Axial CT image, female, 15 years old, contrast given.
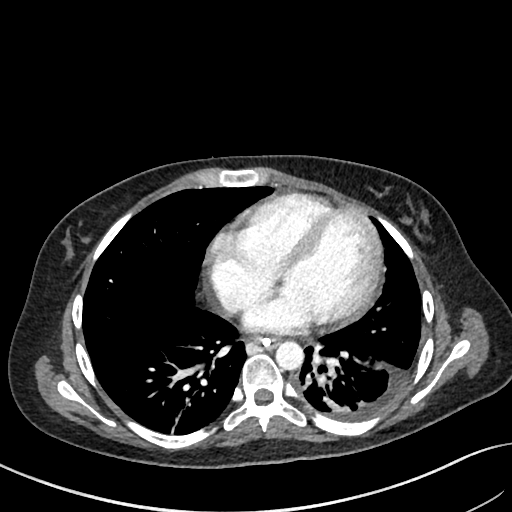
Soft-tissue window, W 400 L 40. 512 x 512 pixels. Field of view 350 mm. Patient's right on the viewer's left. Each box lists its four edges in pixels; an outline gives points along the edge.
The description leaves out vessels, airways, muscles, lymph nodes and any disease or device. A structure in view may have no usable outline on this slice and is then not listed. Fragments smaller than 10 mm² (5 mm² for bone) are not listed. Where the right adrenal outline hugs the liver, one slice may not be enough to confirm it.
Anatomy:
Spinal canal at left=254, top=388, right=273, bottom=406. Right lung at outline (252, 186) (262, 186) (265, 195) (240, 212) (211, 240) (195, 291) (197, 300) (206, 309) (228, 321) (238, 331) (246, 354) (238, 382) (225, 408) (207, 425) (184, 434) (150, 429) (127, 415) (108, 396) (94, 372) (82, 331) (83, 297) (92, 268) (125, 224) (156, 200) (183, 189) with a hole (226, 345) (229, 348) (227, 353) (218, 357) (216, 354). The left lung is at outline (309, 347) (313, 349) (311, 360) (312, 368) (311, 371) (304, 378) (301, 379) (300, 371) (305, 358) (305, 350); outline (375, 222) (399, 245) (413, 267) (422, 311) (419, 345) (411, 365) (394, 371) (385, 391) (376, 399) (361, 402) (355, 409) (329, 400) (328, 409) (322, 411) (309, 403) (304, 392) (313, 382) (322, 385) (332, 377) (338, 362) (320, 354) (318, 340) (359, 319) (373, 305) (384, 280) (383, 248); left=320, top=366, right=326, bottom=371. Heart at outline (283, 192) (318, 194) (352, 206) (369, 219) (381, 243) (384, 276) (377, 297) (360, 316) (334, 331) (309, 337) (251, 332) (220, 314) (206, 294) (204, 266) (213, 239) (249, 206). Esophagus at left=254, top=333, right=281, bottom=354. The right breast is at left=59, top=217, right=93, bottom=264. Left breast at outline (365, 182) (404, 186) (421, 197) (433, 212) (433, 241) (424, 243) (414, 236) (368, 193) (364, 186). Skeleton: outline (61, 381) (66, 382) (88, 406) (103, 418) (112, 421) (115, 425) (108, 425) (86, 405) (76, 400) (64, 397) (58, 391) (58, 383); left=72, top=296, right=81, bottom=327; outline (77, 344) (79, 344) (83, 348) (89, 360) (93, 372) (94, 385) (87, 379) (81, 370) (76, 355); outline (128, 214) (129, 217) (125, 223) (98, 256) (94, 258) (95, 251) (105, 235) (119, 220); outline (130, 422) (137, 424) (152, 432) (167, 436) (184, 436) (200, 430) (206, 433) (207, 435) (199, 441) (186, 446) (177, 448) (167, 448) (149, 441) (139, 435) (129, 426) (128, 424); left=220, top=170, right=257, bottom=186; outline (258, 354) (267, 356) (280, 371) (279, 374) (283, 383) (281, 397) (304, 416) (305, 425) (300, 426) (281, 415) (273, 415) (268, 419) (264, 431) (259, 423) (259, 418) (251, 415) (229, 430) (224, 428) (225, 420) (234, 410) (239, 409) (246, 400) (243, 385) (244, 366) (250, 358) with a hole (261, 387) (267, 388) (274, 395) (273, 401) (266, 406) (258, 406) (254, 402) (254, 392); left=233, top=388, right=242, bottom=399; left=286, top=384, right=296, bottom=396; outline (317, 414) (332, 420) (345, 423) (360, 423) (376, 418) (377, 420) (371, 427) (362, 433) (356, 435) (343, 435) (335, 434) (319, 427) (314, 420); outline (380, 218) (390, 224) (407, 242) (412, 253) (411, 257) (405, 252) (387, 230) (379, 219); outline (462, 340) (466, 340) (469, 342) (469, 347) (467, 351) (463, 355) (451, 360) (444, 367) (430, 390) (419, 400) (413, 403) (411, 401) (412, 398) (432, 382) (443, 364) (449, 357) (454, 346); outline (429, 339) (432, 341) (433, 344) (431, 358) (424, 372) (415, 382) (419, 359) (422, 350); left=422, top=291, right=433, bottom=321. Outer skin contour: outline (272, 154) (321, 156) (374, 166) (403, 176) (432, 195) (451, 218) (472, 261) (510, 306) (510, 383) (432, 425) (372, 449) (339, 457) (226, 469) (160, 467) (116, 459) (61, 441) (31, 423) (12, 394) (8, 357) (36, 260) (55, 226) (83, 201) (151, 168) (185, 160).